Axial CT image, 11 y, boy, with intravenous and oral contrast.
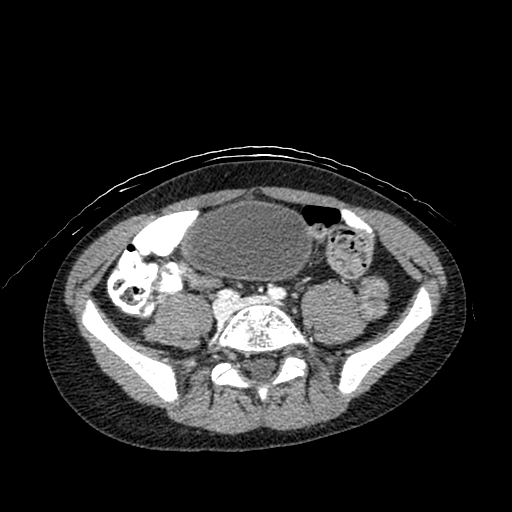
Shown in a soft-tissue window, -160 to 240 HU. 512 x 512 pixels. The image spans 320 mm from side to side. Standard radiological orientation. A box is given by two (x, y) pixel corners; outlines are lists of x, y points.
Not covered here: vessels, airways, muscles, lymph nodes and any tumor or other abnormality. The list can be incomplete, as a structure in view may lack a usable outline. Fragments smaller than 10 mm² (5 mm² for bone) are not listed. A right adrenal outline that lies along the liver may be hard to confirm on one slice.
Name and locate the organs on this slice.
Large intestine at outline (129, 241) (135, 245) (140, 258) (144, 262) (158, 263) (158, 273) (152, 282) (154, 310) (148, 317) (143, 319) (129, 316) (109, 300) (106, 292) (106, 279); outline (180, 261) (185, 262) (195, 272) (204, 275) (215, 276) (221, 279) (223, 281) (222, 286) (217, 290) (209, 291) (198, 290) (191, 287) (184, 277); outline (303, 204) (336, 208) (347, 227) (363, 229) (373, 236) (373, 255) (369, 266) (361, 276) (345, 278) (329, 266) (326, 258) (328, 238) (326, 236) (322, 239) (315, 239) (312, 236) (308, 223) (300, 213); (358, 274)-(389, 321); about 30.7 cm² on this slice. Small intestine at outline (184, 210) (199, 210) (199, 212) (183, 229) (179, 243) (167, 255) (159, 255) (154, 252) (149, 255) (144, 255) (134, 242) (135, 236) (156, 218); (155, 258)-(182, 294); outline (341, 208) (345, 208) (347, 210) (352, 211) (369, 226) (372, 229) (372, 231) (369, 231) (360, 226) (353, 226) (346, 223) (343, 218) (340, 209); about 11.1 cm² on this slice. Urinary bladder: outline (246, 202) (281, 206) (302, 218) (309, 230) (310, 249) (295, 273) (275, 280) (237, 278) (198, 269) (186, 259) (182, 251) (182, 237) (190, 224) (222, 208); about 31.7 cm² on this slice. Skeleton: outline (89, 300) (104, 323) (118, 338) (142, 355) (161, 362) (171, 369) (177, 394) (173, 400) (167, 401) (161, 397) (129, 364) (98, 339) (83, 324) (82, 316); (211, 363)-(247, 387); outline (262, 305) (273, 306) (283, 312) (302, 336) (304, 342) (292, 342) (274, 349) (259, 351) (246, 351) (220, 343) (220, 337) (224, 330) (240, 311); (259, 387)-(266, 398); outline (289, 357) (294, 357) (304, 362) (305, 366) (303, 368) (303, 374) (285, 381) (274, 383) (273, 382) (282, 370) (282, 367) (286, 359); outline (422, 288) (428, 294) (431, 308) (430, 315) (377, 361) (366, 372) (355, 389) (348, 393) (343, 392) (339, 386) (342, 371) (348, 358) (359, 351) (379, 343) (391, 334) (405, 319). Outer skin contour: outline (256, 156) (298, 157) (342, 170) (390, 196) (425, 223) (454, 259) (465, 289) (467, 316) (455, 348) (419, 390) (391, 411) (359, 427) (304, 443) (233, 452) (163, 451) (130, 445) (105, 435) (67, 403) (46, 363) (42, 331) (56, 273) (68, 253) (88, 231) (160, 180) (206, 162).